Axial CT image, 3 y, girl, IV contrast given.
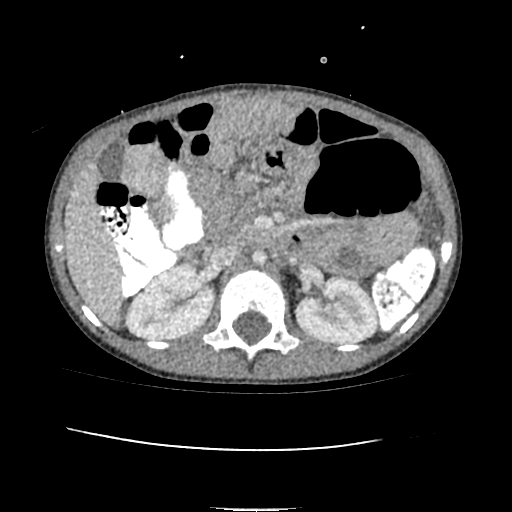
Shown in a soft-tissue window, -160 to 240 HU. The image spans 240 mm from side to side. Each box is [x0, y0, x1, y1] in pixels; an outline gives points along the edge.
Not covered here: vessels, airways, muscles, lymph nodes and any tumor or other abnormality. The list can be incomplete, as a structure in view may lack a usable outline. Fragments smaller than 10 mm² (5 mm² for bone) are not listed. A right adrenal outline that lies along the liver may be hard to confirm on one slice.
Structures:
| Structure | Location |
|---|---|
| Liver | outline 86,164 91,164 96,174 92,190 93,209 113,246 119,267 120,319 116,328 86,302 77,289 68,266 65,211 74,183 |
| Large bowel | outline 101,181 125,182 133,192 142,193 162,243 177,255 174,263 156,273 129,296 122,292 118,253 94,206 94,189; outline 370,136 394,138 413,152 423,180 420,202 401,212 370,218 323,217 305,213 302,196 318,165 318,150 328,144; outline 417,246 427,248 434,257 435,265 431,281 419,301 403,320 391,330 382,332 379,328 379,316 372,295 374,277 |
| Gallbladder | [95, 138, 126, 180] |
| Small bowel | outline 248,94 268,95 290,104 325,106 380,128 378,134 318,146 316,165 302,187 300,208 306,216 330,219 367,220 411,213 419,223 413,244 366,277 351,277 321,269 287,253 277,237 263,233 215,235 180,250 167,246 148,197 143,191 133,190 125,179 127,128 134,122 167,116 197,102 |
| Right kidney | outline 186,262 195,267 195,291 208,285 215,288 215,299 205,322 197,329 174,338 147,338 131,333 125,318 134,299 154,277 |
| Duodenum | outline 240,234 272,237 277,241 277,246 273,247 266,245 225,244 214,248 211,251 206,263 203,265 198,265 184,259 184,254 186,251 198,242 212,238 |
| Vertebral canal | [234, 311, 269, 342] |
| Left kidney | outline 333,276 354,281 371,300 377,323 375,332 367,339 354,343 330,342 309,335 300,326 296,316 297,305 310,296 319,298 326,306 329,301 323,293 322,286 |
| Bone | [82, 306, 100, 325]; [148, 340, 167, 349]; outline 250,270 264,273 281,291 284,300 285,330 298,340 294,347 284,353 280,349 263,347 249,357 248,352 241,347 215,349 203,338 218,327 221,319 220,301 229,281 238,274 with a hole 248,309 262,312 272,325 270,332 250,347 241,340 231,326 237,315; [338, 344, 357, 351]; [400, 313, 417, 332]; [441, 242, 451, 261] |
| Body surface (skin) | outline 230,83 296,85 351,100 417,130 437,150 449,170 461,217 461,258 451,293 436,319 417,340 366,374 339,381 286,386 214,385 163,379 124,362 92,341 68,314 54,289 44,245 46,211 58,170 76,142 92,128 120,114 |